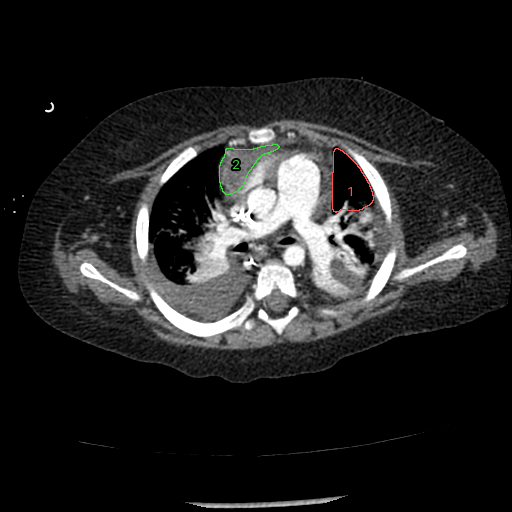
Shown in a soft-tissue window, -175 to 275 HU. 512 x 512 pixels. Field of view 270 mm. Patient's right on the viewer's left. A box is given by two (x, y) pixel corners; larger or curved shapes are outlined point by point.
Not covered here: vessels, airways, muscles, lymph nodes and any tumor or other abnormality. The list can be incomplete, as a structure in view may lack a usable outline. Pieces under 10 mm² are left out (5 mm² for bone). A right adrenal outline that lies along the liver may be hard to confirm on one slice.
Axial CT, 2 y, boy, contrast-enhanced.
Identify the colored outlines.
1: left lung
2: thymus
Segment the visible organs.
Right lung: outline (216, 144) (223, 145) (226, 151) (225, 198) (212, 211) (209, 229) (195, 246) (192, 272) (185, 283) (176, 284) (162, 275) (151, 253) (148, 237) (151, 205) (159, 188) (183, 165) (204, 148); 18.9 cm²
Thymus: outline (272, 144) (277, 144) (279, 147) (273, 151) (263, 154) (256, 161) (248, 172) (243, 185) (237, 191) (230, 194) (225, 194) (222, 191) (219, 182) (219, 165) (224, 156) (225, 149) (252, 149); 4.2 cm²
Esophagus: (245, 253)-(262, 267)
Spinal canal: (266, 292)-(287, 313)
Left lung: (332, 148)-(373, 212); 5.4 cm²
Bones: outline (84, 263) (91, 264) (105, 279) (120, 288) (134, 292) (137, 295) (137, 298) (134, 299) (99, 279) (84, 275) (80, 269) (81, 265); (136, 207)-(148, 258); outline (152, 291) (179, 314) (201, 323) (217, 322) (231, 315) (242, 307) (247, 298) (250, 298) (253, 301) (254, 307) (245, 316) (240, 324) (213, 335) (199, 336) (184, 331) (174, 325) (156, 305) (151, 295); outline (189, 148) (192, 148) (195, 151) (195, 155) (187, 160) (166, 180) (162, 181) (161, 178) (170, 164); (245, 321)-(252, 329); (249, 129)-(273, 143); (256, 264)-(295, 298); outline (294, 307) (297, 309) (296, 314) (281, 329) (280, 332) (259, 316) (259, 311) (263, 310) (269, 320) (282, 319) (285, 318) (289, 314) (290, 310); outline (353, 153) (364, 158) (378, 173) (383, 181) (388, 193) (390, 203) (389, 219) (380, 204) (370, 181); outline (392, 251) (395, 253) (395, 257) (386, 282) (383, 287) (372, 298) (367, 299) (366, 298) (374, 277) (382, 265) (384, 259); outline (457, 245) (461, 245) (465, 248) (466, 252) (463, 256) (458, 258) (444, 259) (428, 265) (404, 277) (399, 277) (403, 271) (416, 268) (442, 256) (451, 248)
Skin surface: outline (322, 77) (363, 80) (408, 99) (451, 127) (490, 162) (510, 212) (510, 296) (500, 307) (461, 325) (387, 341) (321, 371) (246, 382) (196, 377) (163, 365) (131, 359) (75, 339) (35, 313) (22, 293) (18, 278) (18, 258) (28, 207) (49, 173) (99, 122) (135, 100) (165, 90) (192, 86) (252, 86)